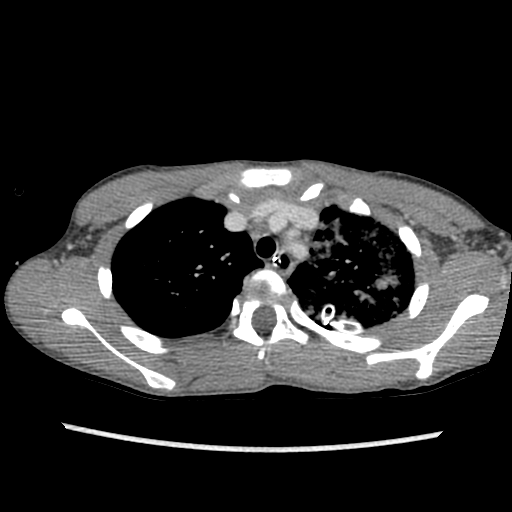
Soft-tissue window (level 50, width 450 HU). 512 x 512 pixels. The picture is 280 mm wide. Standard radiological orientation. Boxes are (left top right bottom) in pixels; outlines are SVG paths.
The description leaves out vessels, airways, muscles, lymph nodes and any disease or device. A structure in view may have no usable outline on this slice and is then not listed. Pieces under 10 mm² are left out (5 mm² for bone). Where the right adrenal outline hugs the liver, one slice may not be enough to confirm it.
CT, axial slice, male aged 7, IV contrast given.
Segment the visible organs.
Spinal canal at (253 308 274 331). Right lung at outline M187 197L222 205L226 210L223 226L230 232H245L250 237L257 266L243 277L241 290L233 298L231 310L220 325L203 333L161 337L140 327L116 300L112 291V256L121 238L153 210Z. The left lung is at outline M330 204L380 220L397 234L412 255L415 288L407 308L387 323L365 328L353 319L336 317L332 310L328 313L323 310L318 323L301 308L285 282L278 265L280 257L285 254L300 260L308 253L310 234L318 223L319 213Z. Esophagus: (272 250 293 273). The bones are at outline M71 307L79 310L95 331L118 352L137 364L172 380L174 382V385L170 389L166 387H152L147 382L144 375L136 367L116 355L105 346L91 330L77 324H75L74 326L71 324H67L62 319L61 315L66 309Z; (97 267 111 297); outline M123 327H132L151 334L157 339L159 347L162 348L163 351L160 353H152L143 350L124 335L122 331Z; (125 203 151 227); outline M235 299L238 302L240 313L245 302L252 300H256L259 302V305L252 312L250 323L252 328L262 341L260 345L250 343L234 335L233 332L239 326L240 317L239 313H232L233 303Z; (242 169 291 187); outline M261 270H271L276 273L281 278L285 286V291L283 293L278 294L272 290L271 286L265 279H253V276Z; outline M275 304L282 306L285 310L288 320L298 330L307 336L305 343H301L291 338H283L276 342L271 341L273 329L277 323L276 311L274 307Z; outline M294 301L297 303L298 307L312 321L322 328L330 331H337L341 334L346 335L372 337L378 342V344L373 349L365 352H356L335 346L325 336L305 325H302L294 319L290 311V308Z; (300 183 322 200); (350 198 369 214); outline M474 294L485 296L488 299L487 306L481 313L474 314L466 319L438 350L432 362L431 373L425 378H419L416 375L420 362L414 357L396 358L372 364L367 362L366 358L372 354L411 351L431 343L446 328L459 304L466 297Z; outline M403 227L409 228L417 238L421 250V253L419 255H417L409 249L400 237L399 230Z; (409 284 428 317). Skin surface at outline M300 159L322 160L365 170L394 171L422 178L458 195L490 221L510 232V301L495 345L482 364L439 383L411 390L345 394L273 387L247 394L161 397L84 373L48 357L24 339L10 321L3 298L10 277L24 261L60 237L81 196L105 177L139 165Z.